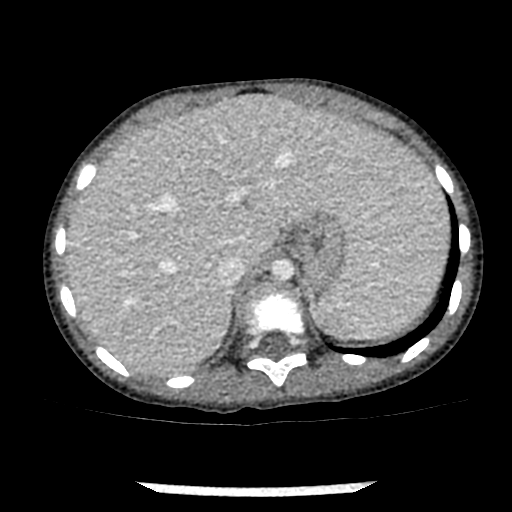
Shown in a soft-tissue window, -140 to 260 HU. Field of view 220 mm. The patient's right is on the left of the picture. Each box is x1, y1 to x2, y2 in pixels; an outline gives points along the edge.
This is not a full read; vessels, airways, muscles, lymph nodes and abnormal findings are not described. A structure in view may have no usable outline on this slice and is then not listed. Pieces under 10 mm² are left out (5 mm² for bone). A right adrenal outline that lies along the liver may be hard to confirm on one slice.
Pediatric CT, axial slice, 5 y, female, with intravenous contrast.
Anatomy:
The liver is at outline [250, 95, 287, 98, 383, 132, 401, 145, 388, 149, 376, 163, 344, 228, 330, 213, 308, 215, 279, 231, 257, 262, 249, 265, 228, 256, 217, 264, 217, 278, 228, 289, 229, 322, 219, 344, 200, 365, 174, 376, 157, 376, 133, 369, 89, 332, 78, 311, 67, 264, 67, 238, 72, 213, 104, 161, 132, 136, 196, 108]; area 97.5 cm². Vertebral canal at x1=259 y1=331 x2=290 y2=360. Stomach: outline [319, 215, 329, 215, 340, 229, 338, 271, 332, 282, 322, 290, 316, 289, 307, 278, 294, 238, 296, 227, 301, 221]; area 5.0 cm². Left adrenal: outline [303, 278, 309, 283, 314, 292, 317, 316, 324, 330, 318, 328, 314, 324, 310, 307, 310, 298, 304, 286, 302, 280]. Spleen: outline [397, 149, 407, 150, 422, 160, 443, 193, 450, 226, 449, 252, 443, 273, 425, 311, 401, 331, 388, 337, 365, 340, 332, 335, 322, 323, 319, 303, 341, 274, 346, 233, 370, 179, 383, 158]; area 31.0 cm². The left lung is at outline [454, 255, 456, 257, 455, 272, 450, 283, 447, 304, 439, 320, 416, 341, 394, 353, 390, 353, 388, 355, 366, 355, 358, 352, 357, 351, 360, 351, 365, 348, 377, 348, 379, 346, 385, 346, 397, 340, 401, 340, 415, 330, 417, 330, 432, 315, 438, 307, 440, 300, 444, 295, 449, 281, 450, 267]; area 2.2 cm². Bone: x1=56 y1=230 x2=66 y2=252; x1=60 y1=288 x2=75 y2=314; x1=78 y1=165 x2=95 y2=188; x1=97 y1=348 x2=126 y2=374; x1=168 y1=376 x2=192 y2=387; outline [294, 354, 302, 354, 305, 357, 305, 361, 303, 364, 292, 368, 287, 373, 283, 382, 280, 384, 276, 384, 273, 382, 265, 372, 258, 369, 253, 369, 249, 366, 250, 361, 256, 358, 266, 358, 274, 362, 277, 362, 287, 356]; x1=254 y1=294 x2=301 y2=332; x1=344 y1=354 x2=363 y2=364; x1=403 y1=339 x2=427 y2=361; x1=436 y1=167 x2=452 y2=191; x1=450 y1=282 x2=461 y2=311; x1=460 y1=226 x2=469 y2=251. Body surface (skin) at outline [270, 78, 309, 78, 353, 88, 398, 109, 436, 141, 465, 182, 479, 223, 482, 271, 473, 313, 457, 341, 431, 367, 404, 383, 369, 395, 337, 402, 226, 414, 161, 407, 131, 399, 108, 386, 84, 365, 66, 342, 52, 315, 44, 284, 43, 245, 58, 190, 89, 142, 136, 102, 181, 86].